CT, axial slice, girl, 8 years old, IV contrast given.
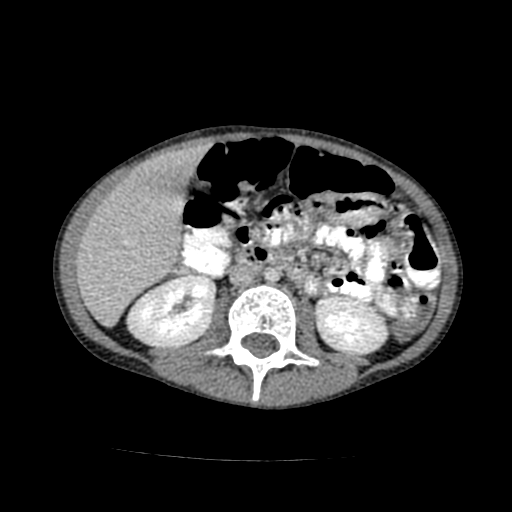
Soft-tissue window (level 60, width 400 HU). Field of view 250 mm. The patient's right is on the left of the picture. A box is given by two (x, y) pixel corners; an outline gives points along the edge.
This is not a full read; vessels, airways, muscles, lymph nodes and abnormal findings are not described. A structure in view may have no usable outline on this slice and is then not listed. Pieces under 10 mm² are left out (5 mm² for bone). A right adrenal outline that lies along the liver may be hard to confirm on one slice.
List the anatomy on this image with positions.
Liver: outline (202, 144) (207, 147) (187, 175) (179, 195) (179, 234) (173, 267) (136, 293) (112, 325) (102, 324) (85, 304) (76, 274) (77, 250) (86, 225) (108, 194) (135, 167) (155, 156)
Duodenum: (236, 244)-(275, 270); (286, 261)-(308, 288)
Small intestine: outline (280, 193) (302, 203) (332, 197) (402, 198) (419, 211) (431, 232) (441, 259) (439, 284) (420, 291) (411, 307) (390, 321) (373, 304) (359, 297) (339, 293) (307, 297) (303, 293) (304, 286) (310, 274) (330, 259) (327, 250) (270, 246) (261, 241) (240, 247) (235, 243) (236, 228) (254, 221) (264, 204)
Large intestine: outline (256, 134) (288, 136) (368, 160) (391, 172) (399, 181) (401, 192) (382, 196) (344, 194) (301, 200) (288, 191) (284, 172) (251, 214) (233, 224) (233, 252) (223, 278) (198, 270) (174, 272) (182, 243) (182, 195) (200, 159) (218, 140); outline (432, 290) (435, 290) (437, 292) (437, 304) (435, 312) (427, 327) (423, 332) (407, 342) (396, 340) (390, 328) (391, 323) (393, 321) (401, 320) (414, 307) (420, 294)
Right kidney: outline (185, 275) (206, 276) (215, 284) (215, 306) (204, 333) (191, 342) (165, 347) (148, 345) (135, 337) (126, 325) (134, 303) (157, 286)
Left kidney: outline (328, 296) (353, 298) (374, 308) (387, 324) (388, 333) (384, 342) (367, 354) (346, 353) (325, 342) (316, 325) (315, 308) (319, 300)
Bones: outline (263, 285) (279, 290) (287, 296) (294, 309) (294, 345) (298, 351) (318, 363) (310, 365) (289, 362) (282, 367) (268, 369) (261, 380) (259, 396) (254, 400) (252, 369) (245, 364) (235, 363) (230, 353) (219, 355) (211, 352) (230, 341) (232, 331) (228, 319) (234, 302) (243, 292) with a hole (253, 331) (273, 334) (280, 343) (279, 350) (261, 359) (252, 355) (239, 341)
Skin surface: outline (222, 126) (269, 131) (304, 130) (339, 138) (405, 172) (427, 190) (449, 222) (462, 265) (462, 290) (457, 311) (446, 334) (429, 355) (397, 375) (336, 399) (291, 409) (257, 409) (200, 397) (120, 369) (99, 359) (80, 343) (60, 310) (53, 281) (56, 239) (69, 210) (91, 184) (134, 154) (178, 134)